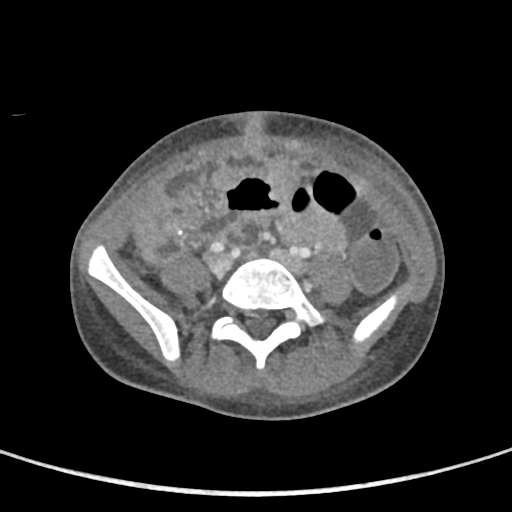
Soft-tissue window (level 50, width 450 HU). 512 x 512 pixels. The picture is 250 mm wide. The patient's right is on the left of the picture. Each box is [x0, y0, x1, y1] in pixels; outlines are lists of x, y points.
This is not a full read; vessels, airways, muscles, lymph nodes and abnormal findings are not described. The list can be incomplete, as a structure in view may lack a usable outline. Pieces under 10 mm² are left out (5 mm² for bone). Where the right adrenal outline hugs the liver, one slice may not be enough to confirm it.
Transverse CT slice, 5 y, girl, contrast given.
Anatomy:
[{"structure": "small intestine", "location": ["outline 248,150 295,154 320,166 290,194 288,204 293,213 304,213 314,204 340,217 354,204 363,201 375,210 378,221 348,250 318,241 310,246 287,245 282,239 282,222 278,218 238,243 219,239 195,240 190,239 188,233 219,214 224,201 220,188 195,186 190,192 201,216 182,219 173,235 159,237 138,248 130,234 132,218 154,187 194,162"]},
{"structure": "large intestine", "location": ["[142, 237, 184, 265]", "[290, 170, 357, 215]", "outline 372,227 382,229 392,239 397,249 399,266 395,276 383,290 369,295 362,293 355,285 350,270 350,259 358,241"]},
{"structure": "bones", "location": ["outline 99,246 104,248 110,261 129,286 146,301 171,318 176,328 179,352 179,355 175,359 169,360 164,356 154,331 143,316 123,296 89,273 89,261 94,250", "outline 223,317 231,318 231,322 254,341 265,340 274,330 287,322 297,323 300,328 300,333 295,337 290,337 280,342 265,357 263,367 259,368 256,365 256,357 245,346 232,339 218,339 212,336 212,329 215,322", "outline 258,259 273,260 281,264 293,277 306,300 318,312 322,321 311,325 304,319 297,319 296,311 292,307 243,308 228,301 223,296 224,288 242,265", "outline 392,296 395,297 395,303 387,316 367,337 360,341 356,340 354,334 359,324 369,314"]},
{"structure": "skin surface", "location": ["outline 248,110 314,116 347,126 368,137 387,151 414,181 431,210 441,237 444,255 441,302 432,333 417,361 400,379 375,395 310,417 290,420 233,417 122,383 107,374 91,357 73,316 69,267 76,235 88,214 121,173 152,144 186,124"]}]